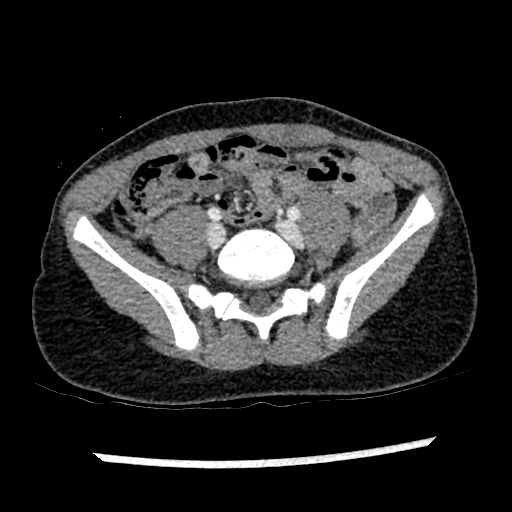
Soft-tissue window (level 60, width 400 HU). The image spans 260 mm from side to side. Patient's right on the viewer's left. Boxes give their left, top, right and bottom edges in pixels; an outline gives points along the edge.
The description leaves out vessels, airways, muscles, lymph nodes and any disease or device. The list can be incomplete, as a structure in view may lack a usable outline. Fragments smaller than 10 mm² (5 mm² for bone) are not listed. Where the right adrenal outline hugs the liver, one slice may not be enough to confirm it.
Axial CT, 10-year-old female, with intravenous contrast.
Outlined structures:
Large bowel: outline (169, 154) (179, 155) (180, 162) (160, 180) (155, 188) (148, 209) (154, 223) (153, 233) (148, 237) (136, 239) (135, 226) (114, 214) (112, 210) (113, 200) (139, 163) (153, 157); left=351, top=215, right=378, bottom=247
Small bowel: outline (237, 134) (247, 134) (260, 142) (280, 146) (286, 152) (335, 147) (371, 162) (384, 171) (393, 184) (393, 219) (382, 227) (351, 202) (329, 189) (320, 188) (304, 193) (292, 202) (280, 202) (270, 219) (246, 226) (234, 225) (224, 220) (214, 206) (219, 199) (223, 198) (236, 216) (245, 216) (257, 207) (250, 181) (235, 171) (223, 174) (224, 188) (215, 195) (206, 196) (195, 191) (192, 199) (176, 203) (157, 217) (150, 213) (159, 185) (185, 157) with a hole (297, 160) (314, 160) (317, 163) (305, 174) (298, 170) (296, 164) (289, 164) (281, 172) (267, 164)
Bone: outline (82, 216) (88, 220) (121, 258) (141, 272) (165, 282) (173, 289) (197, 332) (198, 340) (192, 349) (181, 348) (175, 343) (170, 321) (160, 303) (149, 291) (116, 265) (73, 237) (74, 229); outline (317, 284) (322, 284) (325, 289) (319, 302) (312, 297) (308, 297) (304, 312) (289, 314) (276, 319) (270, 326) (265, 339) (260, 336) (258, 327) (254, 322) (239, 318) (225, 320) (217, 317) (212, 305) (201, 308) (188, 296) (188, 288) (191, 285) (202, 286) (212, 296) (228, 292) (239, 301) (239, 308) (242, 311) (254, 317) (264, 317) (270, 315) (283, 305) (282, 299) (286, 290) (297, 288) (309, 292); outline (246, 230) (263, 230) (282, 239) (294, 256) (288, 270) (276, 277) (264, 280) (241, 279) (224, 272) (218, 264) (220, 252) (233, 237); outline (421, 195) (424, 195) (431, 204) (434, 212) (433, 218) (404, 240) (369, 276) (353, 303) (347, 333) (341, 338) (332, 337) (326, 326) (341, 282) (348, 274) (378, 254) (394, 238)
Body surface (skin): outline (260, 97) (297, 98) (333, 108) (418, 144) (440, 161) (463, 212) (477, 277) (475, 321) (461, 353) (448, 367) (428, 379) (400, 389) (360, 396) (263, 397) (193, 406) (153, 407) (101, 396) (63, 380) (51, 369) (38, 347) (32, 325) (32, 293) (52, 206) (65, 180) (104, 146) (156, 116) (192, 104)